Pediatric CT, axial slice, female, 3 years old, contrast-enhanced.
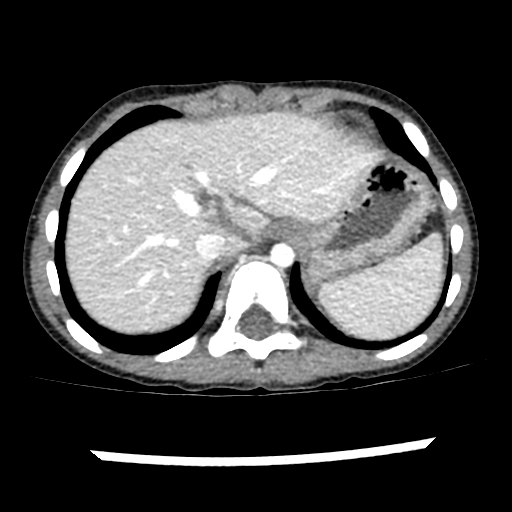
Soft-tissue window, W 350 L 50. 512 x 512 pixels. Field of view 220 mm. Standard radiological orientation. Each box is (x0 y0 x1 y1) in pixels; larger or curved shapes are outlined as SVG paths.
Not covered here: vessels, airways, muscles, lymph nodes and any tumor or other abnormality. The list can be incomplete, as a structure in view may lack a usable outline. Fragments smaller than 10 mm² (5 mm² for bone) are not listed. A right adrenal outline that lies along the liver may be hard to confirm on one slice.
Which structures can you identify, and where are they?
| Label | Position |
|---|---|
| Right lung | outline M147 106H160L173 114L156 117L126 131L93 157L77 180L69 198L61 240L65 277L73 299L85 317L106 332L124 338H136L139 342L149 339L151 344L162 335L183 326L196 313L208 283L216 278L211 306L200 325L190 335L166 349L138 353L122 351L103 343L74 318L62 294L56 265V244L60 210L67 188L88 151L119 120Z |
| Liver | outline M262 112H284L305 117L326 135L346 144L374 148L385 157L363 170L342 207L323 221L311 222L267 213V225L250 245L220 257L210 265L193 308L169 327L151 332H123L92 317L77 297L67 262L70 210L76 192L92 165L115 143L153 124L207 122Z |
| Spinal canal | outline M251 307L263 308L268 311L272 317V328L270 332L261 339H251L246 337L240 331L238 326L239 319L242 313Z |
| Esophagus | outline M279 220H288L305 226L306 232L303 240L297 241L285 236H272L269 232V228L272 223Z |
| Left lung | outline M294 269H296L298 272L297 276L299 278V284L305 297L324 320L344 338L343 341L333 339L325 333H323L298 306V304L292 296V291L290 288V281L292 279V273Z; outline M374 109L380 110L388 114L401 127L406 138L417 151V153L425 161L428 170H424L415 163H413L401 153L395 151L388 144L380 132V128L372 114V111Z |
| Stomach | outline M381 161L398 164L425 183L430 192L425 215L410 238L386 257L340 271L321 282H312L308 275L311 257L306 243L308 230L331 220L349 200L364 171Z |
| Heart | outline M341 109L357 110L369 116L376 129V139L368 144H356L336 138L323 130L318 123V117L323 113Z |
| Spleen | outline M435 232H439L443 244L439 287L430 311L411 329L384 339L361 338L338 324L320 302L318 289L321 285L379 264Z |
| Skeleton | (45 210 57 241); (46 261 59 295); (60 149 84 185); (67 320 101 353); (156 338 195 362); outline M254 261L268 264L278 271L287 299V321H278L260 303L253 301L241 313L234 330L256 341L278 332L290 333L301 343L295 348L273 349L262 359L252 357L243 348L214 356L210 353L208 345L224 320L234 273L241 266Z; outline M423 334L426 336L425 341L420 346L401 357L395 359H383L377 356L381 352L389 350L416 336Z; (404 123 428 155); (440 179 456 209); (446 274 460 305); (450 225 463 252) |
| Outer skin contour | outline M317 79L366 84L405 103L434 134L465 187L478 237L476 280L462 316L428 356L398 373L345 381L306 392H187L141 385L108 375L79 360L51 337L36 317L26 293L23 277L26 229L36 197L52 165L100 108L124 93L151 86L224 80L275 82Z |